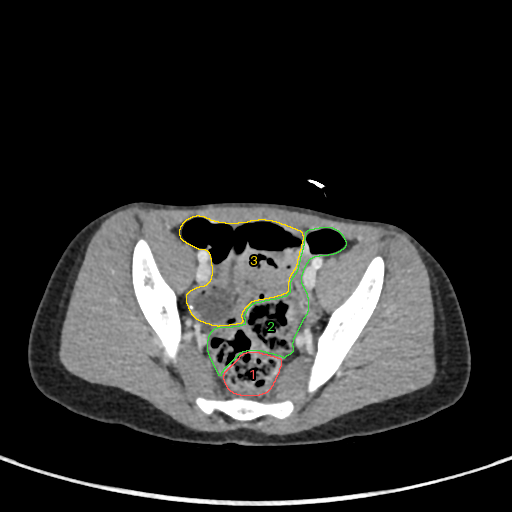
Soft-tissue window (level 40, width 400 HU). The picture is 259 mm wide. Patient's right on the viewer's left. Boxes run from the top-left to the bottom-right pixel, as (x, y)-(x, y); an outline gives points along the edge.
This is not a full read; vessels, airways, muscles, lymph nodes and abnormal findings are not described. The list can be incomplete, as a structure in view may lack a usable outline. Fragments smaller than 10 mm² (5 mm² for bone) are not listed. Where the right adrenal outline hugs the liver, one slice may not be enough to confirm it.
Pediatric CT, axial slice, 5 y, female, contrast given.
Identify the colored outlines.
1: rectum
2: large intestine
3: small intestine
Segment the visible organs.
Small intestine: outline (196, 215) (226, 223) (272, 220) (300, 230) (303, 240) (296, 267) (289, 278) (288, 291) (252, 301) (242, 312) (241, 323) (217, 326) (196, 319) (188, 308) (186, 294) (210, 280) (211, 259) (206, 250) (186, 243) (179, 235) (182, 223)
Large intestine: outline (319, 227) (338, 230) (346, 245) (336, 253) (315, 256) (306, 264) (301, 282) (308, 297) (308, 311) (293, 339) (293, 351) (284, 358) (260, 350) (243, 351) (218, 375) (207, 351) (210, 332) (217, 327) (244, 324) (244, 314) (255, 302) (285, 296) (290, 291) (290, 281) (298, 268) (305, 232)
Rectum: (223, 352)-(281, 395)
Skeleton: outline (140, 241) (145, 242) (149, 247) (161, 277) (175, 295) (179, 317) (179, 341) (172, 356) (167, 353) (160, 338) (146, 319) (134, 290) (132, 261) (134, 249); (197, 398)-(292, 419); outline (378, 257) (383, 262) (383, 281) (371, 315) (337, 369) (324, 382) (311, 390) (309, 383) (320, 337) (333, 313) (354, 292) (370, 263)
Outer skin contour: outline (141, 202) (178, 206) (230, 202) (280, 204) (340, 218) (380, 222) (403, 230) (436, 260) (455, 292) (470, 351) (469, 377) (463, 392) (450, 406) (411, 425) (326, 445) (278, 449) (170, 442) (90, 419) (64, 408) (38, 388) (30, 372) (28, 343) (36, 310) (56, 264) (74, 237) (107, 212)